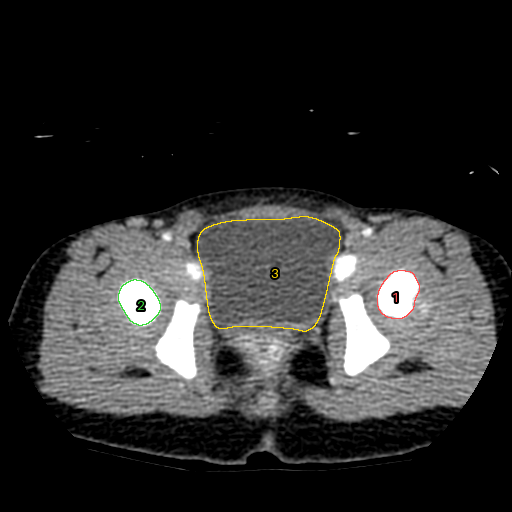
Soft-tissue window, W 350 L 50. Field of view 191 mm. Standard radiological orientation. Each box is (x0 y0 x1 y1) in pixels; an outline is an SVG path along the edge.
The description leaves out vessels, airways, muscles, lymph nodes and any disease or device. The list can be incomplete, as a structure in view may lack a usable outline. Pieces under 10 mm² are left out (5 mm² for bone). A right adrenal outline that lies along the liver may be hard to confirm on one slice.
Transverse CT slice, 2 y, male, with intravenous and oral contrast.
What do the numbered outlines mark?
1: left femoral head
2: right femoral head
3: urinary bladder
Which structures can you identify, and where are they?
| Structure | Location |
|---|---|
| Urinary bladder | outline M299 216L321 220L336 228L340 236L323 306L315 325L306 331L270 326L216 327L208 312L204 276L197 252L200 232L213 224L231 220Z |
| Rectum | outline M253 329L289 332L295 335L298 340L299 350L287 375L277 389H265L255 384L245 366L225 343L229 337Z |
| Right femoral head | (118 279 160 325) |
| Left femoral head | (377 270 419 318) |
| Other bones | (155 300 199 378); (187 264 200 279); (334 255 356 280); outline M353 294L361 297L366 315L378 332L388 341L389 347L384 354L368 364L361 371L350 375L344 367L347 333L346 323L339 301Z |
| Outer skin contour | outline M266 186L307 188L367 206L421 211L473 232L510 261L506 303L510 302V307L477 383L456 414L435 437L413 451L383 459L332 465L291 464L263 458L235 465L174 460L99 445L72 432L34 383L12 329L14 301L33 263L56 241L107 220L155 210L209 192Z |